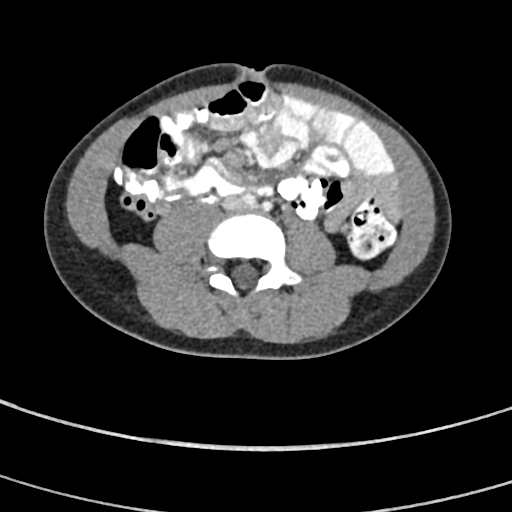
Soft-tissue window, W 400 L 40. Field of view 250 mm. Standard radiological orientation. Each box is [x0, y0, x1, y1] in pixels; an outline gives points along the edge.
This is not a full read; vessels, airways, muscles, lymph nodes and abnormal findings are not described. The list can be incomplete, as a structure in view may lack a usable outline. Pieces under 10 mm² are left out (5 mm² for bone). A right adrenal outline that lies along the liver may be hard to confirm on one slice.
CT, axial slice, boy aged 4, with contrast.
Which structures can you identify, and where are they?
Large intestine: outline 150,114 155,114 161,124 157,145 159,161 154,176 167,192 182,197 171,204 165,216 156,216 145,222 131,210 121,206 120,197 123,187 114,179 114,170 120,159 124,140; [195, 194, 220, 203]; outline 297,173 327,175 340,179 344,187 343,200 330,210 313,219 297,217 276,191 276,185 280,180; outline 371,194 377,197 381,210 395,228 397,234 391,246 369,259 360,260 357,259 350,250 347,236 350,231 350,218 352,214 362,200; 20.9 cm²
Small intestine: outline 245,79 261,80 274,92 342,112 368,124 383,143 399,180 401,211 398,221 390,218 379,194 371,191 342,220 337,231 325,230 325,216 346,199 344,180 328,173 289,173 275,182 269,196 249,192 220,196 214,188 189,197 167,189 156,173 161,164 162,116 215,100; 49.0 cm²
Bones: outline 249,214 266,218 279,228 285,246 283,263 300,278 298,282 289,284 284,282 277,288 257,290 260,278 272,267 268,260 260,257 220,257 210,249 208,241 221,223 234,216; [209, 273, 235, 294]
Skin surface: outline 215,63 251,68 293,64 325,74 355,90 391,116 415,138 436,166 450,203 451,230 447,253 437,277 424,296 382,332 347,349 304,359 247,359 179,353 146,343 108,325 79,303 59,278 46,247 44,207 50,183 64,158 97,123 130,99 182,71